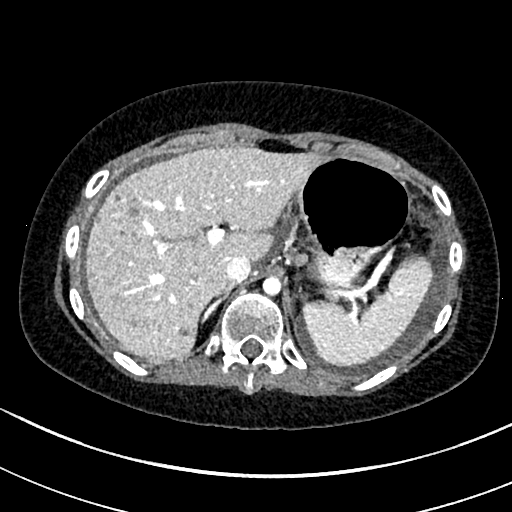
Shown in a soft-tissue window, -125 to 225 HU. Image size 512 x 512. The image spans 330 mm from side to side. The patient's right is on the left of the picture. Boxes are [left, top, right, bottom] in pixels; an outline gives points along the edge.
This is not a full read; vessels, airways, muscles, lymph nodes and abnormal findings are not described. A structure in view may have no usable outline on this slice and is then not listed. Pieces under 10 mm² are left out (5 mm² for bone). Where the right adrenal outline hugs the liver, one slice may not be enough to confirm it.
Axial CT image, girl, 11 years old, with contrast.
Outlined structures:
The liver is at outline 228,147 311,154 327,159 316,164 302,185 288,198 270,230 275,236 268,252 258,260 235,255 226,262 227,284 201,310 191,349 170,360 142,357 114,336 92,302 86,262 94,220 111,191 129,174 199,150; 124.4 cm². Right kidney at [204, 303, 216, 318]. Right adrenal gland at outline 234,280 235,283 224,300 223,293 217,296 216,295 224,290. Spinal canal: [242, 340, 260, 357]. Stomach at outline 339,155 372,160 395,174 409,192 410,211 400,235 373,257 354,282 345,287 326,287 307,277 313,249 299,214 297,195 317,165; 44.9 cm². The spleen is at outline 414,253 427,258 432,275 419,306 399,338 384,351 357,365 338,367 323,360 308,333 302,311 304,305 312,300 333,302 346,308 356,322 374,299 386,292 388,282 401,261; 29.6 cm². The bones are at [65, 226, 79, 257]; [70, 289, 83, 318]; outline 104,170 108,172 106,180 92,196 86,196 85,191 88,182 95,174; outline 115,352 119,352 130,358 146,373 138,375 126,369 115,359; [206, 336, 219, 354]; outline 246,294 265,297 279,310 282,324 279,354 285,365 285,368 279,373 272,373 266,363 255,365 252,363 263,351 263,346 254,337 248,338 239,349 247,363 235,361 227,367 226,371 223,369 223,358 226,354 222,346 222,321 229,306 239,296; [247, 374, 252, 387]; outline 289,339 291,340 296,351 306,365 303,369 300,369 295,366 286,357 284,353 285,350 283,349 283,346; outline 392,366 395,367 395,370 388,378 366,389 356,389 356,386 367,381 379,372; outline 434,186 437,186 446,195 450,205 449,214 444,213 436,203 432,193 432,188; outline 446,305 448,305 451,308 448,320 440,330 435,332 434,327 438,315; [449, 242, 462, 270]. Skin surface at outline 227,80 290,82 370,96 420,119 458,153 485,202 499,264 499,305 493,338 484,358 465,380 426,403 370,421 300,431 239,430 185,423 127,407 71,381 36,355 20,322 20,272 36,208 60,164 91,129 123,106 169,88.